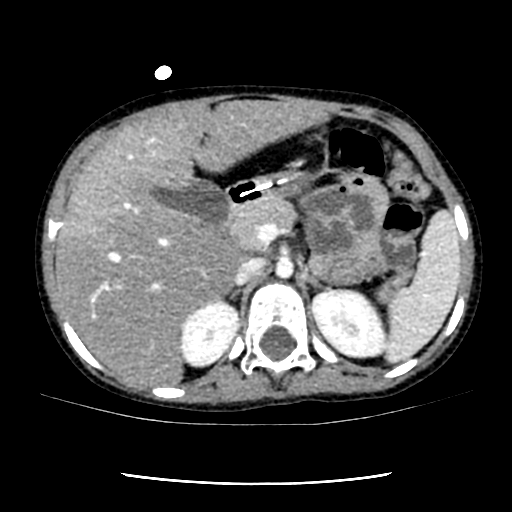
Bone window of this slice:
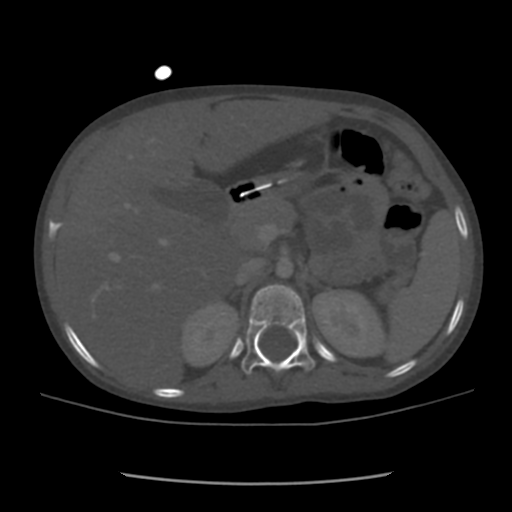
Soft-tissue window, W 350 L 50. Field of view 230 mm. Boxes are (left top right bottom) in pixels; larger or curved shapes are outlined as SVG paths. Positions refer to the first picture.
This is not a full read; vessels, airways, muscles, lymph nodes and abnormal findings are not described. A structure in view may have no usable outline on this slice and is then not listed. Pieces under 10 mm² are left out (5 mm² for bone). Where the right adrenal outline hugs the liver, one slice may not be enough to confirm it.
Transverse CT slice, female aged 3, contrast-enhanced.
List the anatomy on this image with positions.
- Liver: outline M234 99L290 102L325 110L332 118L270 144L223 173L194 165L193 178L181 185L152 181L146 186L147 195L153 203L170 212L224 229L249 257L237 265L232 285L225 294L197 305L183 320L178 335L181 379L165 386L138 385L112 371L93 354L75 331L64 308L56 274V253L68 201L91 155L119 128L152 116Z
- Gallbladder: (148 179 228 223)
- Right kidney: outline M219 299L229 303L237 311L238 325L233 339L225 352L213 363L202 367L190 365L183 358L180 350L182 326L195 309Z
- Duodenum: outline M261 177H266L269 180L272 187V191L267 196L257 199L240 209L236 214L231 226H225L224 223L227 220L230 212V207L225 195L226 189L233 184Z
- Right adrenal gland: (229 288 241 299)
- Pancreas: outline M267 199H277L289 202L296 212V220L294 224L288 228H279L274 222L259 223L254 228V232L265 247L260 251L243 249L232 234V228L236 219L247 207Z
- Spinal canal: (260 326 293 360)
- Stomach: (267 169 315 198)
- Small intestine: outline M341 127L364 128L378 139L388 167L383 179L387 190L395 198L419 204L424 211V222L417 238L414 262L382 273L368 274L353 283L333 285L317 277L308 267L309 247L298 230V200L310 190L332 185L342 174L341 162L318 149L321 136Z
- Left adrenal gland: (308 276 323 289)
- Left kidney: outline M329 289L358 291L373 305L383 323L386 338L385 347L378 355L366 358L349 357L324 338L314 319L312 302L317 294Z
- Large intestine: outline M410 268L414 270L410 281L405 286L401 287L385 305L379 303L373 294L374 289L394 274Z; outline M382 135L395 146L404 150L431 184V194L426 203L398 197L389 190L385 180L390 168L382 142Z
- Spleen: outline M440 209L450 213L459 243V277L453 302L439 329L421 349L401 361L387 363V308L397 293L411 284L422 255V237L431 218Z
- Bones: (48 220 62 238); outline M65 323H67L72 328L85 348L98 363L100 366L99 367L93 366L87 362L76 351L66 334L64 328Z; (153 387 183 398); (229 337 243 358); outline M275 284L290 288L301 299L305 315L307 352L314 361V365L307 370L303 366L295 365L278 372L269 367L255 365L248 374L242 368V360L248 353L245 339L252 300L258 290Z with a hole M268 324L291 330L299 340L298 347L277 364L268 360L257 346L259 334Z; (313 337 336 362); (386 360 416 377); (445 299 463 334); (454 206 468 239)
- Skin surface: outline M222 85L319 88L372 96L407 114L445 156L461 180L477 219L482 254L481 287L475 313L461 342L430 375L397 394L379 399L337 403L314 401L237 413L207 414L156 407L113 394L91 381L66 355L42 308L34 257L40 206L59 162L88 126L125 103L165 89Z